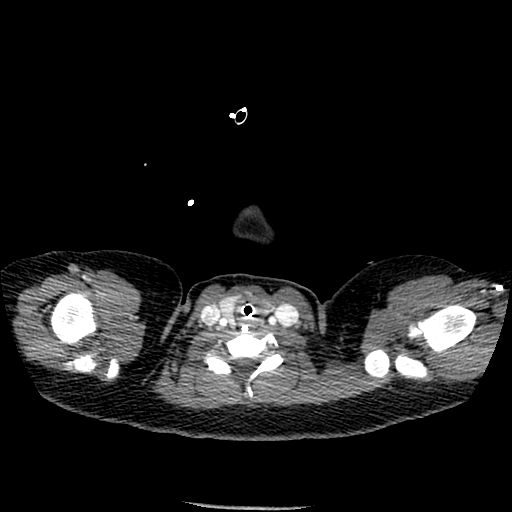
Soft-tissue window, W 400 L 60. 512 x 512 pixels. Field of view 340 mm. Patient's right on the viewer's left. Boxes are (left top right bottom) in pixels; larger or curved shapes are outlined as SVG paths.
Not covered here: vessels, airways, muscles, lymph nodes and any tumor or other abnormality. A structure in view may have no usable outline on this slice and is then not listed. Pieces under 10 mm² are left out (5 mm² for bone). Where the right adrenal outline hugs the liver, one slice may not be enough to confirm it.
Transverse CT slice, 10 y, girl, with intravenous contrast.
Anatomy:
- Vertebral canal: (233 358 253 371)
- Esophagus: (235 324 255 333)
- Bone: (51 293 95 343); (71 355 95 371); (107 359 117 377); (206 353 229 374); (227 334 272 357); outline M272 354H278L283 359L281 363L271 371L260 372L254 377H252V374L266 357Z; (365 350 389 377); (396 356 425 376); outline M455 305L469 310L474 315L475 319L470 332L453 345L440 351H436L430 346L422 333L414 336L409 335L410 331L413 328H416L420 322L448 306Z
- Body surface (skin): outline M58 250H122L148 255L167 264L186 285L222 274H256L295 282L321 297L331 295L373 262L399 255L424 254L474 272H507L510 274V297L483 372L469 395L453 407L344 437L278 441L195 438L81 415L52 403L39 391L10 326L1 296V270L16 260Z; (233 205 276 247)